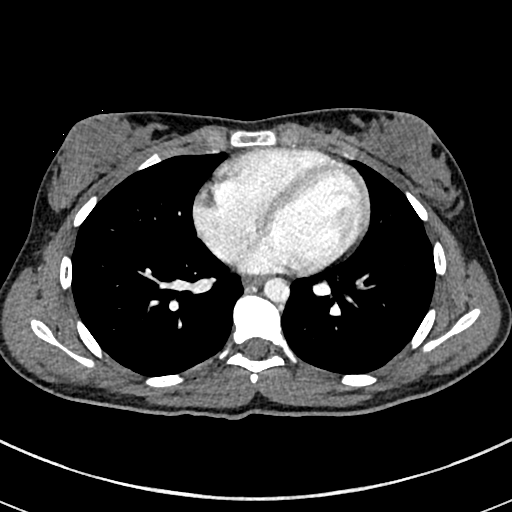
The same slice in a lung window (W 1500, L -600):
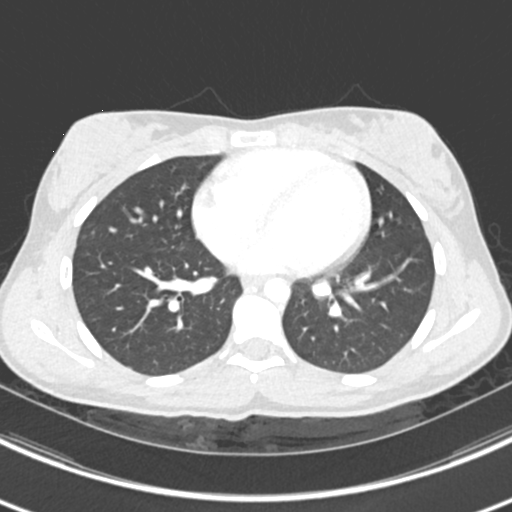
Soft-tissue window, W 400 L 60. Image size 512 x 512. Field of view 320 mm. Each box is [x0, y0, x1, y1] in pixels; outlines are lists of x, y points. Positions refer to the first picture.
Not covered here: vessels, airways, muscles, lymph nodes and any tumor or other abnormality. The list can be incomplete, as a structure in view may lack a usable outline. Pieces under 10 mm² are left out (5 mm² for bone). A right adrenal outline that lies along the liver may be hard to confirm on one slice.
Transverse CT slice, 16 y, female, with contrast.
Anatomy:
Spinal canal: [244, 338, 267, 359]
Right lung: outline 212,154 221,154 223,158 193,196 191,223 195,236 226,268 227,273 239,278 242,291 231,310 227,338 217,351 176,373 145,375 123,365 104,350 82,320 72,290 72,256 78,232 96,205 129,176 176,156 with a hole 145,267 162,281 175,277 194,281 210,275 217,281 203,294 159,290 154,282 136,271 with a hole 173,297 180,303 176,312 167,308 167,302 with a hole 151,299 160,299 161,302 147,313; about 96.8 cm² on this slice
Left lung: outline 357,163 378,173 407,199 431,246 435,278 427,310 411,338 379,367 363,373 341,373 299,357 284,335 282,315 296,280 314,279 311,285 313,294 317,298 332,298 327,278 353,255 368,232 370,193 355,165 with a hole 365,272 370,273 365,283 374,283 375,286 368,290 355,290 354,280 with a hole 344,292 354,300 357,307 345,300 342,295 with a hole 334,301 342,310 340,316 328,313; about 66.2 cm² on this slice
Heart: outline 270,147 300,147 337,158 358,172 367,190 369,220 364,235 341,259 311,275 238,271 204,243 195,226 193,207 196,196 214,170 233,154; about 71.8 cm² on this slice
Esophagus: [242, 274, 269, 287]; about 1.1 cm² on this slice
Right breast: outline 103,114 120,114 135,122 163,122 171,126 176,135 138,150 108,171 69,206 54,211 48,204 47,192 68,134 81,121; about 23.3 cm² on this slice
Left breast: outline 388,112 415,116 434,132 463,190 463,211 456,220 442,217 394,168 309,126 313,122 333,121 352,115; about 27.5 cm² on this slice
Skeleton: outline 34,319 43,323 49,329 56,341 62,346 78,356 91,360 93,362 93,365 90,367 84,365 73,358 60,347 39,337 31,327 31,321; [59, 257, 71, 288]; outline 93,197 96,200 91,210 78,225 74,225 74,218 76,214; outline 78,322 80,322 87,329 99,346 101,352 100,357 94,354 80,337 77,329; [139, 154, 159, 168]; [146, 375, 181, 387]; outline 236,354 240,354 243,357 255,361 267,360 274,356 277,356 283,360 283,364 267,367 261,371 256,372 255,373 258,377 253,382 250,379 250,376 253,373 252,371 241,365 227,362 232,356; [232, 132, 275, 146]; outline 245,296 257,296 267,300 276,308 279,315 279,332 293,356 294,361 289,357 281,345 275,344 269,339 255,336 250,337 241,343 235,341 234,333 236,326 234,322 234,308 238,300; [342, 375, 375, 386]; [406, 193, 427, 219]; outline 431,310 433,310 435,313 432,326 422,341 417,346 413,347 412,339 422,321; outline 476,308 479,310 479,313 469,326 446,338 430,350 424,350 423,348 428,342 436,340 446,334 463,316; [434, 243, 446, 274]
Outer skin contour: outline 326,108 371,108 414,115 434,131 455,160 469,191 483,241 499,281 510,298 510,337 483,364 435,393 371,413 292,417 257,414 228,419 204,415 155,415 64,399 29,382 1,359 1,281 24,243 42,179 62,142 77,123 91,116 113,112 177,112 256,120